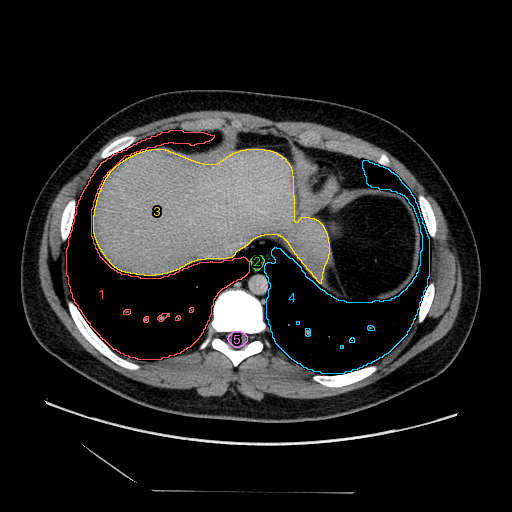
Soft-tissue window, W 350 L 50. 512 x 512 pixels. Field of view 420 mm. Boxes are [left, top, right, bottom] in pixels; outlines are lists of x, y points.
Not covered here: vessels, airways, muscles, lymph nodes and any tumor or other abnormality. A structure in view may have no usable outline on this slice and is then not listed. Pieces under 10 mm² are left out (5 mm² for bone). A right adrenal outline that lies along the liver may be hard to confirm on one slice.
Pediatric CT, axial slice, 15 y, male, IV and oral contrast given.
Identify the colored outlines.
1: right lung
2: esophagus
3: liver
4: left lung
5: spinal canal
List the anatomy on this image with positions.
Spinal canal at [227, 331, 247, 347]. Right lung: outline 169,130 204,132 214,137 194,145 169,142 142,149 126,155 107,173 91,210 91,235 99,255 118,272 141,278 160,278 199,262 220,262 243,256 249,261 249,272 217,294 203,332 190,347 161,359 137,359 113,349 90,326 74,302 66,275 66,248 78,200 100,163 141,140 with a hole 163,313 169,315 160,321 157,318. Left lung at outline 363,160 388,168 415,198 429,238 429,276 411,327 388,353 351,371 321,373 303,367 275,343 266,318 270,284 264,265 275,261 271,250 280,248 321,289 347,302 389,300 407,287 420,264 422,235 418,219 403,195 366,183. The esophagus is at [250, 255, 264, 270]. Liver: outline 151,149 165,149 204,164 216,164 230,154 246,149 270,150 285,158 293,176 294,220 314,218 327,233 329,254 321,283 277,234 254,238 232,257 198,259 167,273 144,275 114,267 99,248 93,233 98,193 116,165 136,153. Bones: [61, 202, 74, 238]; outline 70,304 75,307 93,333 113,354 118,358 137,366 135,368 130,368 120,365 91,344 76,325 70,312; outline 125,137 132,139 129,145 107,156 102,156 102,153 108,146 115,141; [212, 290, 264, 333]; outline 216,339 221,340 230,350 235,351 241,351 245,349 249,344 255,341 258,341 262,345 262,347 261,350 257,353 245,357 237,365 234,365 233,362 224,353 214,348 212,342; outline 367,368 374,368 374,370 369,375 360,380 338,387 325,385 314,378 316,376 338,376; [380, 155, 390, 165]; outline 421,197 429,204 433,212 435,219 435,231 432,235 428,230 420,206; outline 431,285 433,286 434,295 427,313 420,320 420,307 424,295. The skin surface is at outline 178,90 240,90 342,104 392,123 423,148 442,172 465,213 475,239 481,273 473,323 463,346 445,370 426,383 360,413 315,423 263,425 192,419 141,407 79,375 37,341 24,313 20,266 26,228 40,191 58,165 104,120 139,100.